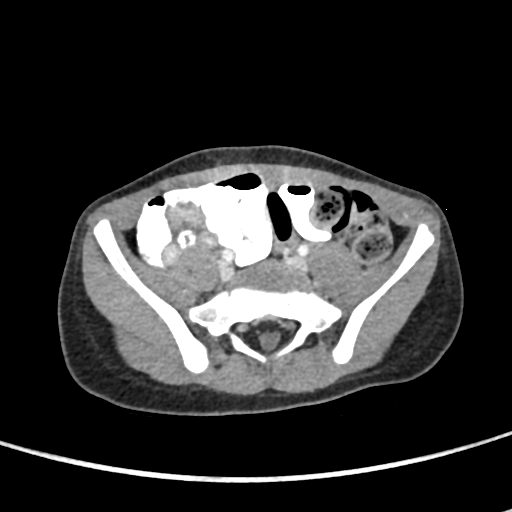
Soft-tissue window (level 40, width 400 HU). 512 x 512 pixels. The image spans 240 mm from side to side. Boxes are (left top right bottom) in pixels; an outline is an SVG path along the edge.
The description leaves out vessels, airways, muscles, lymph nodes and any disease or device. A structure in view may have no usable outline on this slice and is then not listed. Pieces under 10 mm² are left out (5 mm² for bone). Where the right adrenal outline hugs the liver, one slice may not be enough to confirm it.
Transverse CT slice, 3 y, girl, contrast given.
Structures:
Small intestine: outline M247 171L261 174L268 190L263 217L271 230L272 243L267 257L251 265L240 266L235 262V252L229 248H194L182 253L167 269L154 268L141 257L136 246V227L149 197Z; outline M292 180H308L314 186L315 190L313 194V204L308 210L307 215L314 228L317 230H324L331 235L328 240L311 241L303 238L297 233L288 206L278 192L281 184Z
Large intestine: outline M272 190L277 192L283 200L288 210L293 228L300 238L299 243L293 253L291 252V249L288 245H286L280 253L272 252L273 233L265 219L266 197L267 194Z; outline M327 184H341L361 189L380 206L392 237L391 252L385 259L375 263H361L356 260L348 245L334 241L329 231L318 229L312 224L309 211L314 205L316 189Z
Skeleton: outline M103 219L109 222L117 246L131 270L148 289L179 314L190 333L205 348L208 363L204 370L196 373L186 367L175 338L167 324L116 271L94 233V228Z; outline M239 288L282 294L297 291L323 300L337 308L341 314L324 329L311 331L299 345L281 355L278 354L293 340L302 326L297 319L266 314L249 321H236L226 332L213 335L206 326L190 318L189 312L192 308L205 304L223 292L229 295Z; outline M232 335L237 337L250 349L263 356L265 360H259L236 349L232 341Z; outline M420 224H425L433 236L432 243L409 269L373 304L357 333L350 358L344 363H337L334 360L332 352L338 344L352 312L394 274L406 256Z
Outer skin contour: outline M254 145H281L316 152L420 192L438 206L451 231L463 287L461 319L444 354L429 370L408 381L274 413L153 417L133 413L85 390L66 366L57 317L60 281L72 235L83 212L106 193L186 154L215 147Z